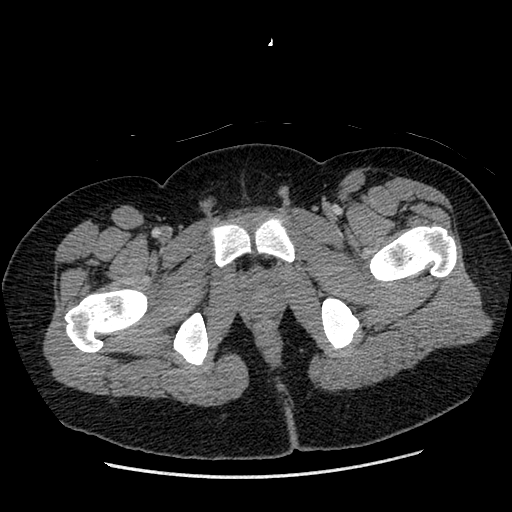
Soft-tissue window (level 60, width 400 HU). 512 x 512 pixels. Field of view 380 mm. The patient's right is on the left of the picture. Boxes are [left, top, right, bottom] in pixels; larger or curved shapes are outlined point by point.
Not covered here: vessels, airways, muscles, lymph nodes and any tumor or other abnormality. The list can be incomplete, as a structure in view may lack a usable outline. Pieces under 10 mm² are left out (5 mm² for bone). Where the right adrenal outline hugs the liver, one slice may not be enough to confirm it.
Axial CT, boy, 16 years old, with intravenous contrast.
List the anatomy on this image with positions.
Right proximal femur: outline 115,290 141,292 147,301 144,312 137,320 125,327 108,331 101,330 99,336 102,345 98,350 90,352 81,349 68,334 66,315 87,296. The left proximal femur is at outline 426,226 441,227 454,242 456,258 446,275 435,276 428,263 424,268 399,278 384,279 373,274 371,262 384,247 407,231 415,227. Other bones: [174, 314, 208, 364]; [214, 226, 249, 265]; [256, 220, 294, 261]; [322, 299, 358, 347]. Skin surface at outline 242,144 284,146 317,160 381,146 406,148 454,168 480,192 510,238 510,293 487,363 475,386 458,407 429,423 364,447 298,451 276,459 252,461 174,459 131,451 70,428 53,411 20,354 1,293 1,278 22,238 48,209 79,188 123,176 163,180 197,156.